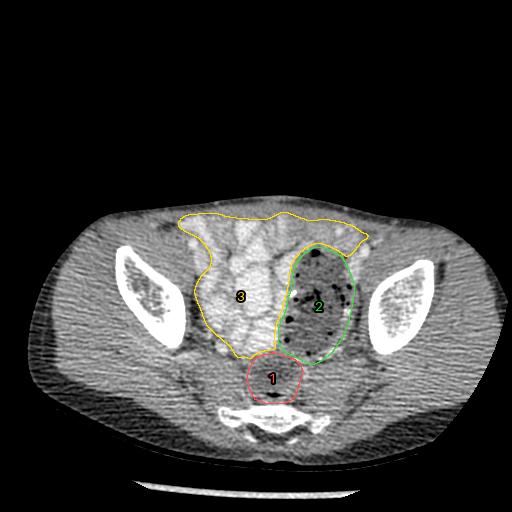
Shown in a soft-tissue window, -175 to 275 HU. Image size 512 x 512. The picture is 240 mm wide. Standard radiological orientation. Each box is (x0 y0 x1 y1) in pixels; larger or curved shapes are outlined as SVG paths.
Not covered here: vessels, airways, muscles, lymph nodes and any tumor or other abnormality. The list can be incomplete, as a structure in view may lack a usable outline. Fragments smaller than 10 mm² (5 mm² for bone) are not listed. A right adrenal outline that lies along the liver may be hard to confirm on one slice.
Transverse CT slice, 6-year-old boy, IV and oral contrast given.
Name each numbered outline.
1: rectum
2: large bowel
3: small bowel
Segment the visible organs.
[{"structure": "small bowel", "location": ["outline M280 212L307 220L344 222L368 236L348 256L321 243L301 251L291 264L285 299L275 327V348L261 351L251 358L237 357L206 325L195 297L196 283L210 265V253L197 237L181 229L178 221L185 215L198 213L266 219Z"]},
{"structure": "large bowel", "location": ["outline M313 247L327 248L343 258L351 274L354 295L341 340L328 356L310 364L280 347L278 327L286 308L294 266Z"]},
{"structure": "rectum", "location": ["outline M272 352L295 359L302 368V374L295 396L284 403H264L254 399L248 388L247 374L251 363L256 357Z"]},
{"structure": "bone", "location": ["outline M124 245H129L143 261L177 286L182 295L185 329L181 342L174 348H168L149 333L119 292L115 274V255L117 249Z", "outline M280 404L308 414L315 420L327 415L329 416L330 421L321 431L316 433L311 429L313 423L311 420H306L303 423L278 433L264 429L252 422H242L237 426L231 427L221 421L218 414V409L223 406L232 410H247L250 406Z", "(246 435 252 441)", "outline M419 259H427L433 264L434 291L425 319L417 333L405 345L390 354H380L373 348L368 329V310L372 294L386 278Z"]},
{"structure": "body surface (skin)", "location": ["outline M264 195L313 198L376 214L440 225L470 244L495 274L504 292L506 306L491 355L455 415L423 445L376 460L332 466L199 457L156 447L101 425L51 398L34 380L28 364L27 344L36 300L57 259L85 228L117 212Z"]}]